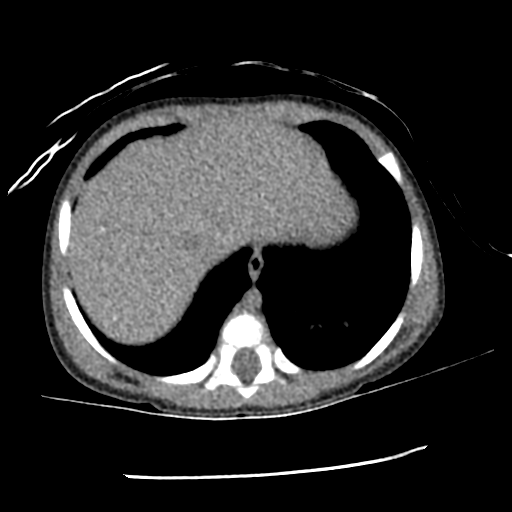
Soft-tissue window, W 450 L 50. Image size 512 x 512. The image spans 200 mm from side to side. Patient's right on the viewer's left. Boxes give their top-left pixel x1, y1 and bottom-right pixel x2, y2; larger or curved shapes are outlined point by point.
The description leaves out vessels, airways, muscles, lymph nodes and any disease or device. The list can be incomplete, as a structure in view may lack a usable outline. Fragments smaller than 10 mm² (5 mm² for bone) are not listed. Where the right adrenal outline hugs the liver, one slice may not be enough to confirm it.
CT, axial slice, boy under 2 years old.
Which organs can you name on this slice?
Liver, right lung, spinal canal, esophagus, left lung and heart.
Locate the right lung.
Outline [245, 248, 250, 251, 245, 265, 250, 285, 223, 318, 215, 342, 200, 365, 180, 373, 159, 375, 125, 363, 105, 346, 103, 338, 126, 348, 149, 346, 165, 338, 188, 313, 209, 274]; outline [166, 128, 170, 128, 173, 130, 168, 133, 152, 133, 146, 137, 138, 137, 136, 139, 132, 139, 128, 141, 120, 149, 118, 149, 109, 158, 106, 158, 106, 155, 110, 148, 120, 139, 139, 130].
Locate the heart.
Outline [286, 128, 293, 128, 310, 135, 322, 149, 329, 170, 326, 172, 318, 170, 313, 167, 290, 140, 285, 131].
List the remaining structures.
Liver: outline [228, 117, 254, 118, 279, 126, 313, 170, 335, 174, 344, 183, 357, 202, 358, 225, 350, 237, 333, 247, 245, 245, 203, 276, 179, 320, 162, 336, 139, 344, 116, 341, 90, 318, 71, 277, 69, 241, 80, 192, 127, 146, 144, 139, 179, 134]
Spinal canal: x1=230 y1=349 x2=262 y2=378
Esophagus: x1=248 y1=250 x2=262 y2=280
Left lung: outline [311, 122, 338, 124, 364, 143, 401, 191, 411, 229, 409, 280, 395, 318, 360, 357, 327, 369, 309, 369, 286, 356, 272, 336, 264, 312, 264, 296, 257, 285, 266, 263, 265, 250, 286, 248, 329, 254, 347, 244, 363, 225, 360, 200, 334, 168, 324, 146, 302, 128]
Bones: x1=58 y1=201 x2=70 y2=253; outline [65, 288, 70, 292, 83, 320, 93, 337, 103, 350, 114, 360, 113, 361, 103, 356, 97, 351, 82, 335, 74, 323, 64, 299]; x1=161 y1=356 x2=215 y2=384; outline [244, 313, 252, 316, 261, 325, 261, 339, 259, 342, 269, 348, 271, 357, 273, 358, 276, 350, 279, 349, 284, 357, 298, 369, 294, 373, 283, 371, 272, 358, 271, 367, 274, 378, 268, 382, 257, 384, 257, 389, 247, 398, 235, 386, 221, 383, 213, 389, 207, 389, 205, 386, 220, 362, 220, 349, 224, 343, 224, 328, 230, 320] with a hole [252, 345, 256, 347, 262, 368, 256, 376, 254, 384, 245, 388, 231, 372, 230, 364, 238, 348]; outline [400, 316, 402, 318, 402, 321, 398, 330, 382, 351, 368, 363, 361, 367, 355, 367, 355, 365, 371, 350]; x1=379 y1=153 x2=400 y2=180; x1=411 y1=226 x2=422 y2=283
Skin surface: outline [260, 94, 303, 94, 342, 104, 376, 128, 399, 153, 425, 201, 441, 256, 445, 299, 437, 326, 417, 352, 392, 373, 342, 401, 293, 415, 261, 419, 188, 419, 112, 399, 89, 389, 77, 381, 58, 358, 48, 334, 42, 305, 46, 226, 66, 167, 101, 124, 133, 104, 172, 96, 244, 97]